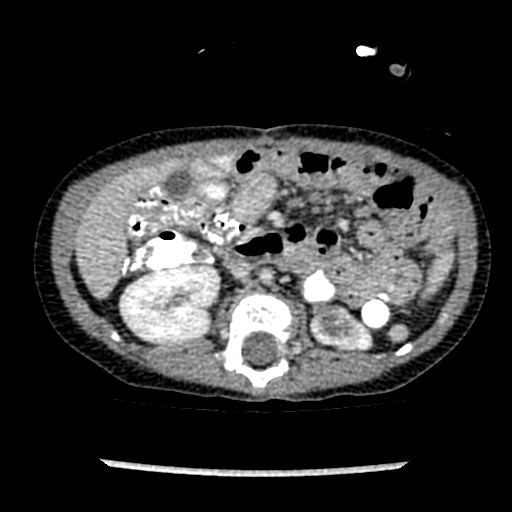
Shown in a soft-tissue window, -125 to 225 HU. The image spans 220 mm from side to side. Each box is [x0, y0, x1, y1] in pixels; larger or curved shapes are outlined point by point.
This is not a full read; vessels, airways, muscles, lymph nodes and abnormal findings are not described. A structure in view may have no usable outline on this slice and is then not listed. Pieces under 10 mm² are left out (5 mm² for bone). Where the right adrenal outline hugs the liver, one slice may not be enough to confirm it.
Axial CT image, 2-year-old male, with intravenous and oral contrast.
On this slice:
[{"structure": "spinal canal", "location": ["[243, 331, 277, 363]"]},
{"structure": "liver", "location": ["outline 177,159 184,161 180,169 152,180 127,203 124,214 123,264 107,293 103,297 96,296 85,281 76,243 77,228 84,211 101,190 124,174"]},
{"structure": "gallbladder", "location": ["[166, 172, 192, 195]"]},
{"structure": "spleen", "location": ["outline 449,250 452,252 453,258 447,273 431,297 427,301 422,303 420,300 422,292 435,260 440,255"]},
{"structure": "small intestine", "location": ["outline 262,145 346,149 382,156 406,166 437,188 450,202 455,215 453,242 439,252 430,251 427,242 412,245 404,251 421,270 422,279 416,293 402,303 395,303 386,290 380,289 364,298 358,307 350,307 339,299 333,278 321,266 302,276 287,273 271,264 264,264 246,274 232,272 210,241 179,224 175,205 177,200 189,197 194,191 195,180 188,169 192,159"]},
{"structure": "large intestine", "location": ["outline 156,183 163,187 173,201 173,218 179,229 208,246 213,254 213,262 183,263 155,270 142,269 122,277 128,256 128,208 140,192", "[303, 269, 335, 301]", "[360, 292, 389, 327]", "[390, 325, 407, 340]"]},
{"structure": "right kidney", "location": ["outline 187,265 211,268 218,277 215,297 203,306 207,317 205,331 195,339 175,343 159,343 142,337 123,317 123,292 146,275"]},
{"structure": "left kidney", "location": ["[312, 310, 373, 349]"]},
{"structure": "bones", "location": ["[112, 333, 118, 339]", "outline 256,294 269,295 281,301 287,306 291,317 290,322 282,330 288,334 283,342 265,330 251,331 242,339 241,363 252,370 262,372 277,366 282,360 287,363 287,369 280,376 268,380 263,387 255,386 246,375 238,373 234,369 227,369 224,365 226,358 223,354 230,339 230,324 234,310 244,298", "[398, 345, 411, 353]"]},
{"structure": "skin surface", "location": ["outline 296,123 347,125 393,135 435,153 470,181 481,202 489,231 490,272 477,316 450,352 408,384 380,395 308,403 242,403 129,385 85,358 61,338 50,323 38,294 33,249 42,211 55,187 75,165 107,146 155,130 216,124 265,127"]}]